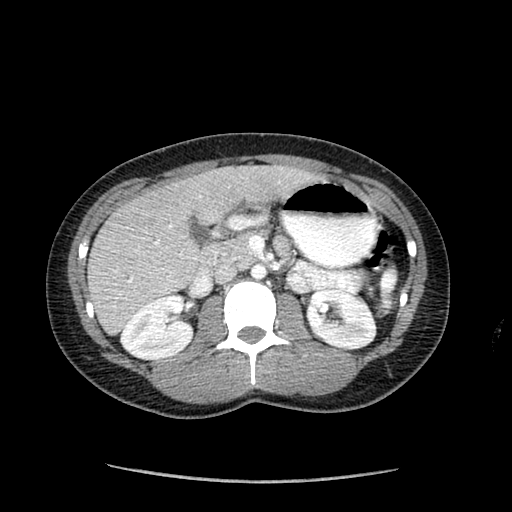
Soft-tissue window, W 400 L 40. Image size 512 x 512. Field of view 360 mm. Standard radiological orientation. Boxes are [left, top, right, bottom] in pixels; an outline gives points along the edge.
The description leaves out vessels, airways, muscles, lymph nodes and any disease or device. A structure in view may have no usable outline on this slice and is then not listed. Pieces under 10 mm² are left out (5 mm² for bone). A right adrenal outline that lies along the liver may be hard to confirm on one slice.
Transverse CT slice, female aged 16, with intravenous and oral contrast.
Outlined structures:
| Label | Position |
|---|---|
| Spinal canal | outline 246,327 257,327 264,332 264,335 256,342 246,342 238,336 238,332 |
| Liver | outline 252,165 283,165 324,177 302,183 276,201 249,203 242,200 209,225 193,217 187,224 187,230 198,246 198,258 189,283 182,289 146,300 129,316 118,333 108,334 92,303 88,270 92,246 109,216 132,199 173,182 216,168 |
| Gallbladder | outline 193,219 202,223 206,226 208,230 208,239 202,243 197,241 190,231 189,226 190,222 |
| Spleen | outline 390,264 393,264 395,266 396,279 392,291 384,299 381,296 381,277 385,269 |
| Stomach | outline 247,205 260,205 265,207 269,212 269,217 267,221 264,224 249,227 240,231 228,229 226,227 228,215 234,210; outline 322,181 344,185 368,203 377,217 375,243 367,256 354,265 327,268 312,263 300,254 279,222 278,207 289,194 302,186 |
| Pancreas | outline 255,228 265,228 268,230 268,235 265,238 256,233 252,234 248,239 248,250 242,258 231,262 217,262 214,259 214,253 221,243 238,234 |
| Duodenum | outline 217,225 221,225 225,229 226,234 217,242 213,248 211,256 213,270 213,286 211,291 205,297 195,298 189,295 187,293 187,290 193,282 196,275 202,249 209,243 212,231; outline 248,255 255,257 258,260 257,262 247,269 240,270 237,264; outline 279,234 284,235 288,239 293,256 292,264 285,271 280,270 284,262 284,259 277,253 272,244 273,237 |
| Small intestine | outline 297,260 302,260 317,268 327,271 362,269 363,276 360,289 357,293 339,287 322,287 307,293 294,291 288,286 286,276 |
| Large intestine | outline 383,227 387,228 391,239 389,258 386,266 381,271 377,273 372,273 365,269 363,267 363,264 372,255 378,242 380,230 |
| Right kidney | outline 168,295 178,295 184,299 184,307 176,315 176,318 186,321 192,327 193,336 190,342 178,352 167,357 153,360 142,360 135,357 125,349 120,340 124,327 140,307 |
| Left kidney | outline 324,289 348,292 358,296 365,303 375,325 375,334 369,343 357,348 341,348 320,339 312,331 307,317 310,297 314,292 |
| Skeleton | [79, 242, 87, 258]; [86, 302, 93, 317]; outline 243,282 260,284 270,290 275,299 275,318 272,331 286,341 285,343 272,344 257,353 255,356 255,381 253,383 250,380 249,356 231,347 218,347 228,336 228,327 224,321 226,289 with a hole 248,325 260,327 265,331 265,335 255,343 245,342 237,334; [400, 293, 407, 305]; [408, 241, 415, 255] |
| Outer skin contour | outline 232,132 295,134 350,148 397,175 419,197 433,218 449,265 449,309 445,328 435,349 417,372 379,401 334,413 251,403 212,417 167,417 108,395 87,380 58,345 48,316 46,271 56,233 78,198 108,171 132,158 185,140 |